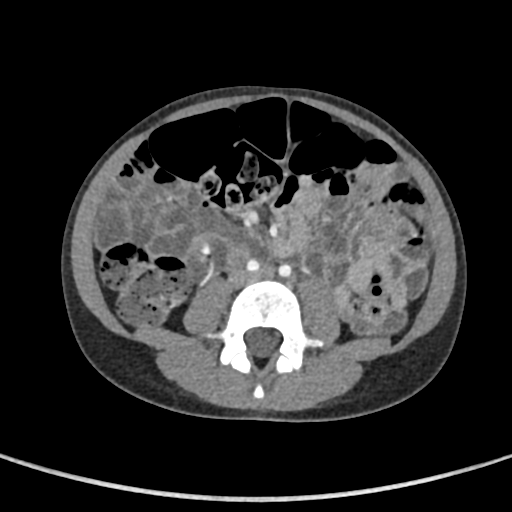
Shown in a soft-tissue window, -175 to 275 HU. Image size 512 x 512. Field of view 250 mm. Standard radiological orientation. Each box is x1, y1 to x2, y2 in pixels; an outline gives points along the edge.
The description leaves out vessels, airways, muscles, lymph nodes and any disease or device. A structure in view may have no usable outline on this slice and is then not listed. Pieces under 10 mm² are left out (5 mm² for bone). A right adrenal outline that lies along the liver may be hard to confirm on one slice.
Pediatric CT, axial slice, female, 5 years old, contrast given.
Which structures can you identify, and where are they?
- Small bowel: outline [371, 137, 381, 138, 395, 149, 397, 158, 421, 186, 432, 215, 435, 243, 428, 264, 427, 282, 421, 294, 411, 298, 405, 306, 392, 303, 384, 277, 375, 270, 369, 273, 362, 293, 349, 295, 350, 314, 344, 321, 336, 312, 327, 286, 300, 264, 249, 259, 236, 268, 215, 272, 196, 283, 189, 264, 178, 255, 154, 254, 132, 238, 119, 239, 102, 250, 94, 244, 96, 211, 104, 188, 143, 139, 152, 162, 158, 168, 192, 186, 214, 207, 227, 212, 243, 212, 241, 222, 245, 227, 263, 224, 275, 236, 277, 224, 270, 202, 288, 176, 301, 178, 328, 169, 355, 171, 366, 160, 366, 140]
- Large bowel: outline [123, 240, 136, 242, 154, 256, 175, 256, 191, 270, 193, 282, 188, 295, 159, 325, 139, 327, 121, 319, 114, 307, 120, 293, 108, 288, 100, 278, 99, 261, 102, 253]; outline [272, 95, 307, 102, 326, 110, 335, 120, 347, 123, 365, 142, 366, 154, 360, 165, 353, 170, 330, 167, 303, 176, 288, 174, 275, 192, 261, 203, 230, 210, 214, 205, 193, 185, 162, 169, 153, 160, 147, 137, 157, 126, 199, 112, 231, 108]; x1=349 y1=272 x2=407 y2=335
- Bone: outline [263, 281, 277, 282, 294, 295, 303, 334, 308, 340, 322, 343, 307, 344, 302, 350, 300, 366, 288, 372, 280, 372, 277, 369, 276, 363, 283, 354, 279, 350, 284, 336, 272, 326, 254, 326, 243, 333, 245, 353, 250, 363, 247, 372, 234, 368, 230, 363, 224, 364, 220, 359, 226, 345, 220, 335, 228, 324, 236, 298, 249, 285]; x1=254 y1=386 x2=263 y2=397
- Body surface (skin): outline [227, 87, 312, 91, 353, 102, 389, 124, 427, 160, 441, 180, 462, 233, 466, 261, 465, 300, 457, 335, 444, 364, 422, 389, 407, 399, 373, 413, 332, 421, 200, 417, 154, 405, 122, 390, 99, 373, 80, 349, 68, 318, 61, 273, 64, 230, 80, 186, 104, 152, 137, 124, 184, 97]